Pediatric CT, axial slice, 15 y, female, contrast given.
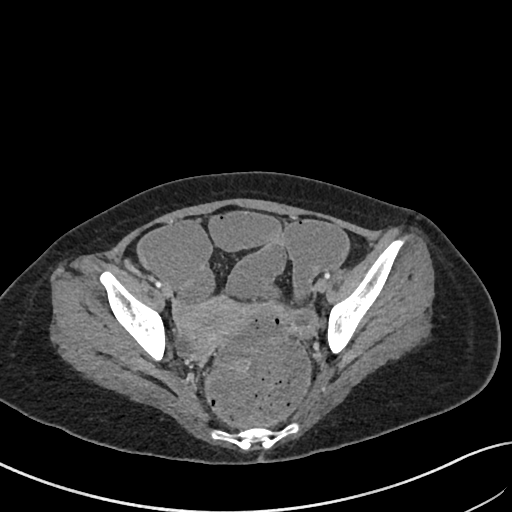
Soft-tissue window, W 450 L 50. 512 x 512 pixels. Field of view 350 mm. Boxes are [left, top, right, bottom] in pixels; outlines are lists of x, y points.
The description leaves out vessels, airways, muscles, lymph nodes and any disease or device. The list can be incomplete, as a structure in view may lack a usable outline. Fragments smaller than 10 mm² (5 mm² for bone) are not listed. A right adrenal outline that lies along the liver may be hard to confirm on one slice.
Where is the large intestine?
Outline 233,210 271,216 283,227 301,219 330,222 347,234 349,251 336,271 322,271 313,279 305,300 294,299 293,264 289,259 284,271 275,278 282,297 234,298 224,290 230,272 257,248 227,252 210,237 213,249 207,264 214,278 212,292 198,303 175,301 167,284 140,264 136,252 138,241 148,232 179,220 198,223 209,237 208,220; outline 265,309 271,310 280,316 290,327 293,336 263,343 238,355 212,364 211,361 213,356 223,343 253,316.
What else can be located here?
- Rectum: outline 286,340 297,340 311,365 308,390 296,409 285,420 272,426 237,428 221,420 206,401 209,370 266,344
- Uterus and cervix: outline 217,295 225,295 231,300 248,305 270,302 282,304 289,312 290,321 288,322 273,309 262,308 227,336 206,360 200,361 196,356 196,347 191,337 177,327 171,307 176,303 184,306 200,304
- Gonads (ovaries): [175, 331, 194, 358]; [290, 308, 318, 339]
- Bones: outline 106,271 137,300 154,310 161,318 165,342 163,355 160,359 157,360 152,357 117,320 110,306 106,288 100,280 101,275; outline 292,424 295,424 297,426 297,430 294,432 287,433 275,441 269,447 264,447 262,444 263,440 255,436 251,439 249,447 246,449 240,447 231,441 225,441 214,438 212,436 214,432 224,432 226,434 239,434 243,431 253,428 263,428 266,430 274,430 277,432 281,432; outline 396,240 400,240 402,243 380,292 358,322 347,343 335,353 328,342 328,321 332,308 355,290 383,251
- Skin surface: outline 230,172 276,172 310,178 413,210 430,220 476,273 495,308 501,345 497,365 487,384 449,411 378,437 300,459 252,465 209,465 118,451 36,421 1,403 1,292 61,236 116,204 174,180